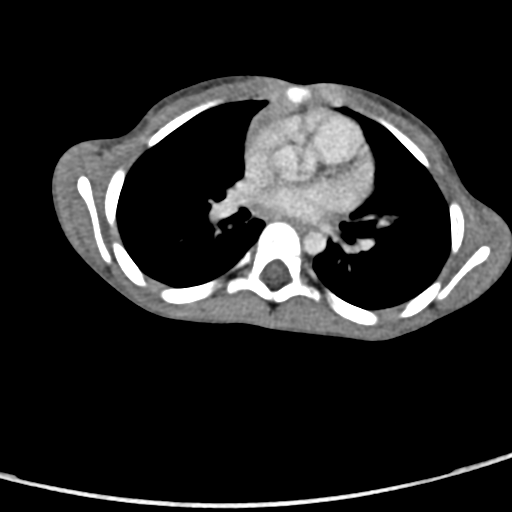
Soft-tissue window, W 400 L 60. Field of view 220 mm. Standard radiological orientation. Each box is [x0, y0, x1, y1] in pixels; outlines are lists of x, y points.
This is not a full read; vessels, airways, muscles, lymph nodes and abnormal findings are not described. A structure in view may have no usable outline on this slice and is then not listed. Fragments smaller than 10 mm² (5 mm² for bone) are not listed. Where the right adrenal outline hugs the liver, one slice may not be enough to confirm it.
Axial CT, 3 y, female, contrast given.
Structures:
[{"structure": "right lung", "location": ["outline 249,101 262,105 249,119 243,134 243,171 223,188 220,199 205,199 209,205 205,222 193,231 210,228 213,243 236,224 227,221 244,210 248,215 237,223 261,221 263,225 257,237 230,267 202,283 177,287 149,275 128,252 118,225 118,201 130,171 149,150 199,114 225,104"], "area": "31.1 cm²"},
{"structure": "heart", "location": ["outline 311,109 328,110 351,120 365,139 373,167 371,186 365,197 350,211 326,221 291,217 268,208 254,195 246,177 247,152 260,132 281,118"], "area": "20.9 cm²"},
{"structure": "thymus", "location": ["outline 275,102 290,102 297,104 299,108 295,111 285,114 267,123 248,144 250,126 253,119 263,109"], "area": "1.5 cm²"},
{"structure": "spinal canal", "location": ["[264, 262, 287, 286]"]},
{"structure": "esophagus", "location": ["[290, 219, 307, 231]"]},
{"structure": "left lung", "location": ["outline 359,117 383,127 427,171 449,214 449,251 434,279 412,297 386,307 360,307 343,299 323,282 314,269 314,260 329,243 339,247 346,256 368,252 376,245 372,235 346,240 342,224 372,221 379,230 391,226 400,217 393,213 358,214 379,188 378,159"], "area": "24.6 cm²"},
{"structure": "bones", "location": ["outline 81,176 87,178 90,184 101,238 110,258 108,262 102,257 100,253 94,234 90,212 85,200 77,188 77,182", "outline 119,170 123,172 123,182 119,191 115,207 114,219 111,224 108,221 105,213 105,197 109,183 113,175", "outline 115,243 119,244 124,249 135,264 142,275 145,283 144,285 138,285 134,283 120,267 114,253 113,245", "outline 209,102 215,103 193,115 154,144 150,145 148,143 150,138 169,122 178,116", "[162, 282, 214, 303]", "outline 278,223 289,226 295,232 299,242 299,280 302,285 314,288 319,293 318,299 297,294 283,301 276,301 273,298 266,299 250,289 228,291 230,282 246,279 249,276 261,235 269,225 with a hole 274,258 279,258 286,264 293,281 276,292 271,292 259,280 258,276 263,267", "[287, 87, 308, 102]", "outline 329,293 353,306 372,313 376,318 375,322 372,324 361,324 340,315 333,308 332,300 329,296", "outline 381,120 394,127 408,138 422,152 428,164 425,165 421,162", "outline 482,246 487,246 489,248 489,253 487,257 467,271 458,280 445,297 439,299 436,296 418,312 409,316 401,315 407,305 413,299 436,283 439,284 439,293 451,281 466,262", "[450, 204, 463, 251]"]},
{"structure": "skin surface", "location": ["outline 239,75 348,85 377,94 410,112 438,138 465,186 510,222 510,270 467,305 418,329 380,340 297,333 248,324 174,319 153,313 124,296 83,260 61,228 52,197 52,181 58,162 68,150 82,142 125,132 154,105 176,91 207,80"]}]